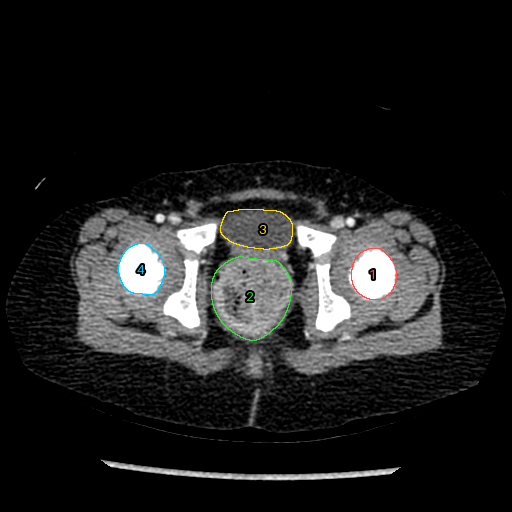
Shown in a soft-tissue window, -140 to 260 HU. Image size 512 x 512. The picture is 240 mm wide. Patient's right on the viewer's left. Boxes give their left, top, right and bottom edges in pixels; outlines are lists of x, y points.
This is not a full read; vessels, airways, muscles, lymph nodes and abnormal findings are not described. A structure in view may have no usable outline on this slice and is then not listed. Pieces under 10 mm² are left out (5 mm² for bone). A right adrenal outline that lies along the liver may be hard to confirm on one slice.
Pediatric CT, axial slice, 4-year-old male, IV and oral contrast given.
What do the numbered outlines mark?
1: left proximal femur
2: rectum
3: urinary bladder
4: right proximal femur
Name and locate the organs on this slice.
Urinary bladder: outline (238, 209) (263, 209) (282, 212) (292, 223) (290, 242) (281, 247) (263, 249) (247, 247) (229, 241) (221, 234) (220, 225) (227, 211); about 5.5 cm² on this slice
Rectum: outline (238, 256) (276, 260) (291, 280) (291, 295) (284, 317) (269, 333) (256, 340) (245, 339) (228, 329) (217, 316) (212, 304) (211, 282) (214, 273) (225, 262); about 11.8 cm² on this slice
Right proximal femur: left=118, top=243, right=164, bottom=294; about 4.3 cm² on this slice
Left proximal femur: left=351, top=248, right=396, bottom=299; about 4.2 cm² on this slice
Other bones: outline (186, 259) (197, 261) (195, 305) (198, 312) (199, 324) (192, 328) (186, 327) (177, 318) (171, 315) (167, 315) (163, 311) (164, 304) (167, 299) (172, 294) (178, 292) (184, 284) (186, 276) (186, 267) (184, 261); left=177, top=223, right=216, bottom=253; left=297, top=226, right=335, bottom=256; outline (327, 263) (329, 264) (328, 274) (331, 291) (334, 294) (341, 296) (347, 302) (350, 308) (350, 316) (338, 322) (330, 330) (323, 331) (318, 329) (315, 323) (319, 308) (319, 289) (316, 265) (323, 265)
Outer skin contour: outline (263, 160) (296, 161) (341, 170) (399, 200) (436, 210) (469, 234) (491, 264) (505, 301) (492, 351) (471, 386) (415, 409) (328, 430) (293, 434) (253, 430) (211, 431) (155, 421) (123, 411) (58, 387) (28, 367) (10, 325) (6, 295) (22, 257) (45, 226) (71, 208) (117, 196) (158, 174) (194, 166)